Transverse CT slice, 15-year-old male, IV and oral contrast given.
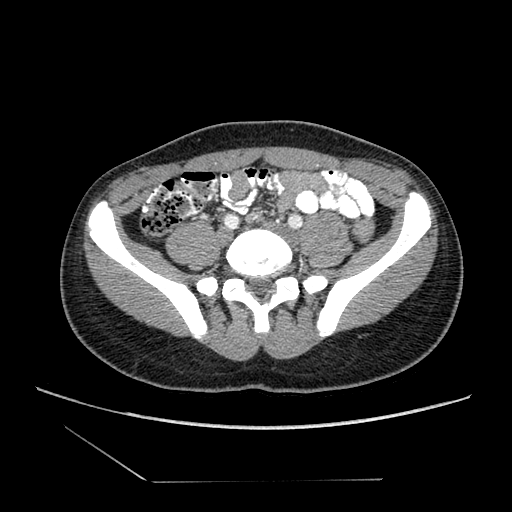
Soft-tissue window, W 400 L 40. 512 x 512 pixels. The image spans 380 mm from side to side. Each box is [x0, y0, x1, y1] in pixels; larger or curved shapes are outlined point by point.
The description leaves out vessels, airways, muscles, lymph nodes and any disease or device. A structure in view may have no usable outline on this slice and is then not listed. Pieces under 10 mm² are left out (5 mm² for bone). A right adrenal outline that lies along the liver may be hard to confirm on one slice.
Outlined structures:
- Small intestine: outline 250,165 264,165 278,170 341,170 365,184 374,203 373,213 351,220 327,209 318,209 307,215 297,212 280,215 276,210 275,192 268,187 261,187 248,210 243,215 238,214 220,201 219,174
- Large intestine: outline 185,171 214,172 218,177 217,201 181,222 164,236 159,238 147,236 139,227 140,211 146,198 164,180; [352, 219, 374, 243]
- Skeleton: outline 100,202 106,202 112,212 121,242 136,260 154,273 182,283 193,294 206,325 205,333 198,338 195,337 175,306 162,292 110,257 92,239 89,234 91,229 88,221 92,210; [197, 277, 217, 296]; outline 283,277 295,278 299,292 297,297 293,300 285,300 268,310 267,315 269,329 266,332 257,332 254,330 253,312 242,301 227,300 222,295 222,288 225,281 231,278 237,278 243,280 244,290 250,293 260,305 269,305 272,296 276,292 277,284 275,282; [226, 229, 292, 276]; [303, 276, 327, 293]; outline 413,192 425,200 429,210 430,226 401,257 378,274 348,302 331,333 320,335 317,327 319,314 334,284 367,269 390,250 401,231 405,204
- Outer skin contour: outline 266,120 310,122 339,130 404,157 428,177 449,212 463,263 459,302 446,333 423,359 409,369 380,381 334,391 283,394 252,388 232,393 178,393 156,389 126,377 82,344 70,327 62,305 60,262 78,205 103,174 180,136 215,124